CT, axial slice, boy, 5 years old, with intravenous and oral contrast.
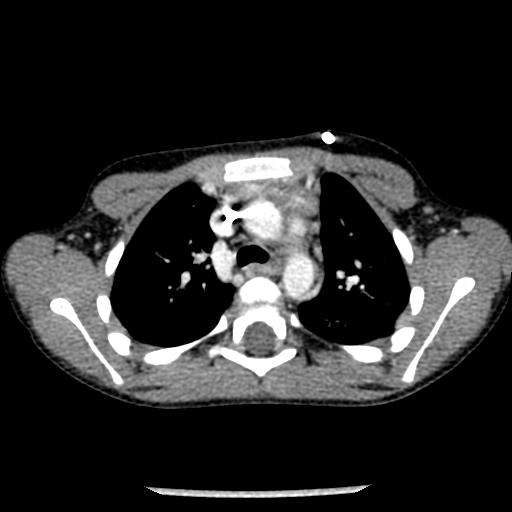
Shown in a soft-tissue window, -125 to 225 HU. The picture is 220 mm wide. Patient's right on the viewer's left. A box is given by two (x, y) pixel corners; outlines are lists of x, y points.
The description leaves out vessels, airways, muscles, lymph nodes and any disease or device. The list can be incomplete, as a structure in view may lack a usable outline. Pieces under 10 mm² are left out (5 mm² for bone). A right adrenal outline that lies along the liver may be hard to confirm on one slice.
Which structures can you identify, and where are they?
- Right lung: outline (187, 181) (198, 184) (215, 200) (209, 218) (215, 236) (211, 257) (218, 271) (233, 286) (233, 300) (216, 325) (202, 337) (176, 346) (151, 346) (133, 339) (118, 321) (112, 310) (110, 287) (125, 247) (139, 222) (166, 192); 26.2 cm²
- Thymus: outline (251, 182) (277, 183) (287, 185) (297, 191) (297, 199) (293, 206) (284, 209) (281, 208) (272, 198) (267, 196) (248, 196) (235, 200) (231, 200) (226, 196) (225, 189) (228, 185) (239, 185); 2.3 cm²
- Spinal canal: (248, 325)-(273, 354)
- Esophagus: (265, 258)-(284, 277)
- Left lung: outline (326, 174) (335, 174) (349, 183) (377, 217) (397, 250) (408, 285) (407, 301) (390, 331) (355, 343) (331, 339) (308, 328) (299, 313) (300, 307) (320, 292) (331, 272) (320, 236) (322, 178) with a hole (337, 268) (357, 274) (359, 284) (349, 291) (341, 289) (330, 274); 20.5 cm²
- Bones: outline (56, 298) (63, 298) (69, 302) (93, 344) (107, 363) (121, 378) (121, 383) (116, 383) (114, 381) (110, 371) (92, 350) (79, 328) (71, 320) (52, 310) (50, 307) (50, 303) (52, 300); (97, 295)-(110, 322); (105, 242)-(123, 275); (108, 332)-(129, 355); outline (193, 342) (196, 343) (181, 352) (175, 359) (168, 363) (152, 364) (144, 359) (145, 356) (150, 352) (165, 348) (183, 346); outline (215, 348) (227, 348) (236, 351) (248, 358) (254, 359) (273, 358) (285, 349) (294, 349) (295, 353) (291, 358) (286, 361) (271, 367) (263, 375) (258, 375) (251, 369) (228, 359) (219, 352) (211, 354) (210, 351); (211, 316)-(227, 334); (224, 157)-(291, 181); outline (266, 305) (276, 308) (277, 314) (284, 320) (285, 336) (282, 339) (280, 339) (270, 325) (264, 321) (255, 320) (245, 327) (240, 340) (236, 343) (233, 339) (234, 321) (249, 309) (258, 308); (240, 277)-(279, 303); (290, 315)-(297, 325); (344, 346)-(381, 362); (391, 327)-(414, 351); (393, 229)-(412, 262); outline (463, 277) (470, 277) (474, 281) (473, 287) (448, 310) (439, 325) (437, 331) (423, 349) (415, 366) (413, 378) (411, 381) (405, 381) (403, 377) (406, 370) (416, 354) (421, 349) (447, 305) (455, 283) (460, 278); (410, 286)-(424, 314)
- Skin surface: outline (320, 130) (350, 132) (390, 146) (402, 154) (441, 197) (485, 214) (510, 228) (509, 303) (489, 333) (467, 357) (419, 391) (396, 401) (364, 407) (230, 405) (160, 409) (139, 406) (98, 392) (56, 366) (36, 346) (1, 292) (1, 252) (24, 234) (67, 218) (78, 207) (96, 176) (114, 162) (147, 152) (277, 138)